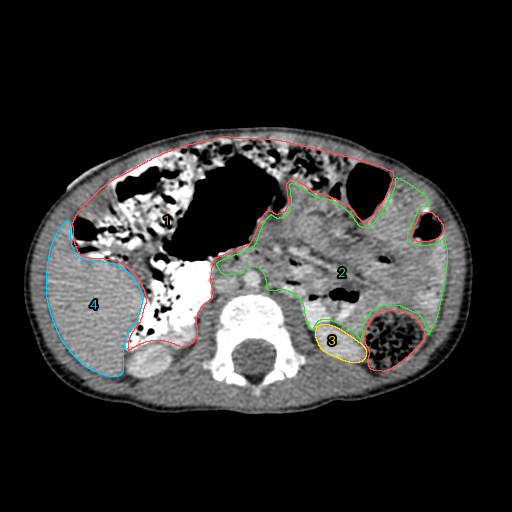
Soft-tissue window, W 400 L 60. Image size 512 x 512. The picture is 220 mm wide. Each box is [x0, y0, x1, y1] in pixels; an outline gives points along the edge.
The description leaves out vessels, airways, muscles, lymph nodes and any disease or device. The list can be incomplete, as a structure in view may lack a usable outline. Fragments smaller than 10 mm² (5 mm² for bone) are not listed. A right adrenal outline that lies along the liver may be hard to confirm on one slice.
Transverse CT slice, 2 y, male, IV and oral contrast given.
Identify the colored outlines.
1: large bowel
2: small bowel
3: left kidney
4: liver
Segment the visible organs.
| Organ or tissue | Where |
|---|---|
| Liver | outline 66,220 71,244 79,257 121,266 141,290 141,308 125,338 123,371 118,376 104,375 83,365 61,340 50,314 46,297 48,255 57,231 |
| Small bowel | outline 396,177 418,189 429,201 428,206 417,211 407,233 408,240 428,245 439,242 443,237 446,243 445,280 437,317 429,334 417,313 399,305 383,305 374,309 363,324 360,339 348,327 329,319 319,320 311,329 306,323 300,299 284,289 268,290 265,276 258,267 250,266 241,272 223,274 216,265 218,261 253,246 270,214 278,218 290,209 290,183 317,197 336,202 360,226 367,227 388,201 |
| Large bowel | outline 223,136 275,139 348,156 392,171 392,182 378,209 366,222 362,222 347,205 291,179 286,184 288,204 285,211 278,214 267,211 249,244 214,259 210,276 213,294 197,314 198,332 194,341 179,346 163,340 151,340 128,350 129,337 140,321 146,302 144,290 136,276 122,263 80,255 74,244 73,219 81,207 114,178 164,152; outline 392,309 404,311 414,316 424,330 424,339 405,359 392,368 384,371 370,369 367,362 369,351 364,341 366,326 377,312; [411, 211, 444, 241] |
| Right kidney | [127, 343, 176, 377] |
| Left kidney | [315, 324, 366, 362] |
| Bone | outline 249,294 265,296 279,307 283,320 278,327 284,328 293,351 304,360 291,377 284,374 283,379 264,383 266,376 275,368 277,351 272,343 263,338 246,338 231,352 233,371 244,379 243,385 228,383 224,378 217,380 208,367 218,349 217,333 224,326 220,320 224,307 234,298 |
| Body surface (skin) | outline 243,127 291,127 345,138 412,168 446,195 465,228 472,256 469,312 453,350 432,371 400,388 369,398 290,413 158,412 98,399 72,388 55,374 42,356 24,299 26,257 45,214 77,177 102,162 165,138 209,129 |